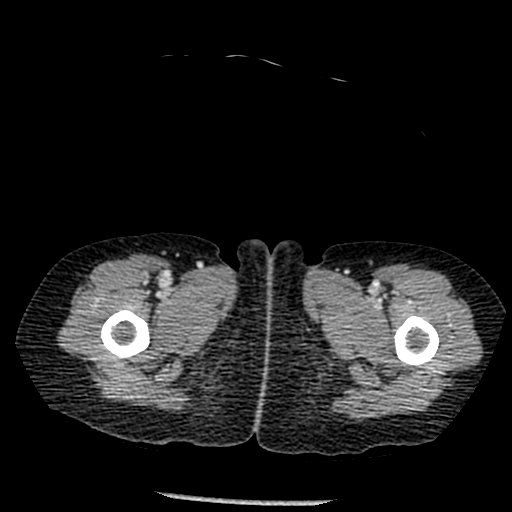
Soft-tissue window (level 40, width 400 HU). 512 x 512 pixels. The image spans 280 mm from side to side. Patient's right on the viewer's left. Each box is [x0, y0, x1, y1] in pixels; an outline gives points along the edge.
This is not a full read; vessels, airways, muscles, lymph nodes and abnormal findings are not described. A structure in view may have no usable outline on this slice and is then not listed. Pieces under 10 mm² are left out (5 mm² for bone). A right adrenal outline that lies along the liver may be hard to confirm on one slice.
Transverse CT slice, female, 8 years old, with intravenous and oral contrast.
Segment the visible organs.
- Upper right femur: outline 125,310 145,321 147,325 148,343 144,348 133,355 119,356 111,352 104,344 102,340 102,331 108,318; area 5.1 cm²
- Upper left femur: outline 410,317 419,318 430,324 434,328 438,338 438,344 434,352 420,363 409,363 402,360 399,357 396,348 396,333 402,324; area 4.7 cm²
- Body surface (skin): outline 158,232 203,238 228,256 251,240 269,244 293,242 311,257 348,242 405,242 437,248 468,264 491,286 502,307 499,332 485,368 463,405 434,438 422,445 382,447 347,455 318,455 277,453 254,443 204,447 117,441 60,413 45,400 22,359 17,332 36,288 62,257 100,240